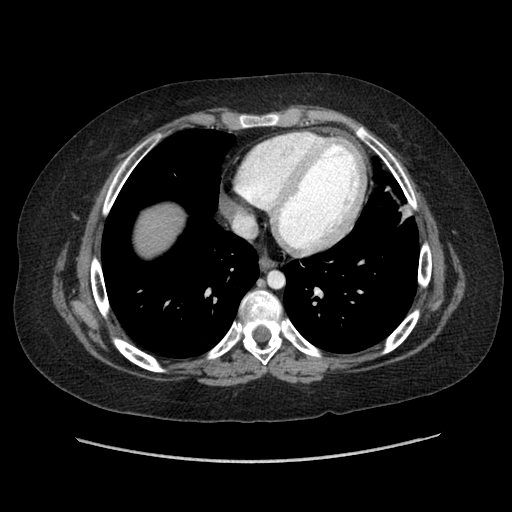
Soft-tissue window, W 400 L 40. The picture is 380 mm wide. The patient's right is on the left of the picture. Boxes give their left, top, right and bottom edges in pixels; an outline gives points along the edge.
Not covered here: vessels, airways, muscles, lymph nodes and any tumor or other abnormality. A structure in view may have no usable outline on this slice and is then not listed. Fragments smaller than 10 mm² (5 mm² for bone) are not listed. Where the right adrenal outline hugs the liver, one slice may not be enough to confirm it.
Transverse CT slice, 13 y, female, with intravenous and oral contrast.
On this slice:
- Spinal canal: outline (259, 326) (267, 327) (270, 331) (270, 337) (265, 341) (257, 341) (254, 338) (254, 332) (256, 328)
- Right lung: outline (196, 129) (217, 130) (234, 136) (221, 163) (217, 206) (212, 217) (224, 230) (242, 238) (253, 248) (259, 275) (240, 299) (229, 328) (212, 347) (198, 355) (168, 357) (135, 341) (114, 312) (102, 269) (102, 236) (122, 187) (141, 160) (173, 134) with a hole (168, 198) (187, 209) (190, 214) (187, 227) (162, 258) (150, 263) (141, 262) (129, 244) (135, 215) (142, 207) with a hole (208, 286) (212, 288) (212, 294) (205, 299) (203, 292) with a hole (213, 295) (218, 298) (215, 304) (211, 302)
- Left lung: outline (376, 160) (401, 192) (400, 197) (389, 184) (383, 189) (397, 205) (398, 224) (412, 219) (417, 228) (419, 254) (415, 293) (403, 318) (384, 338) (358, 351) (328, 351) (311, 343) (286, 312) (284, 268) (294, 260) (303, 268) (302, 260) (326, 252) (351, 232) (378, 185) (374, 178) with a hole (362, 258) (366, 262) (357, 266) (356, 263) with a hole (315, 285) (324, 292) (321, 300) (311, 297)
- Heart: outline (320, 125) (350, 132) (369, 158) (371, 191) (353, 227) (335, 243) (300, 258) (258, 250) (244, 238) (223, 228) (216, 215) (221, 179) (230, 159) (243, 146) (264, 134)
- Esophagus: outline (263, 257) (272, 258) (276, 262) (276, 266) (269, 271) (262, 271) (259, 266) (259, 260)
- Right breast: outline (202, 79) (213, 79) (218, 83) (221, 99) (216, 104) (158, 125) (112, 160) (100, 159) (88, 148) (84, 136) (85, 128) (112, 107) (154, 88)
- Left breast: outline (321, 74) (368, 82) (413, 105) (440, 134) (441, 144) (437, 154) (426, 160) (408, 157) (358, 119) (318, 105) (310, 97) (307, 84)
- Liver: outline (168, 200) (178, 204) (185, 213) (185, 220) (181, 232) (169, 247) (158, 256) (152, 259) (142, 257) (136, 252) (132, 243) (132, 234) (137, 216) (144, 208)
- Skeleton: outline (94, 260) (97, 261) (101, 269) (104, 291) (107, 297) (108, 306) (104, 315) (100, 311) (96, 303) (92, 290) (91, 266); outline (153, 133) (159, 133) (161, 137) (141, 159) (141, 161) (135, 164) (117, 192) (110, 207) (106, 212) (104, 212) (104, 204) (114, 174) (136, 145); outline (117, 339) (151, 356) (162, 370) (153, 371) (134, 363) (127, 358) (116, 346) (114, 341); outline (260, 291) (268, 293) (277, 301) (279, 305) (278, 324) (280, 326) (283, 321) (288, 320) (297, 332) (315, 348) (318, 355) (310, 355) (300, 350) (280, 329) (278, 332) (278, 337) (281, 340) (280, 344) (264, 364) (244, 345) (245, 335) (242, 330) (238, 333) (236, 341) (226, 351) (215, 357) (209, 356) (238, 319) (238, 310) (241, 303) (251, 294) with a hole (258, 325) (265, 326) (272, 335) (268, 346) (263, 350) (256, 347) (256, 343) (251, 336) (252, 330); outline (265, 114) (272, 114) (276, 116) (276, 121) (274, 123) (252, 127) (242, 126) (240, 120) (241, 117) (261, 116); outline (360, 128) (365, 132) (368, 132) (380, 142) (383, 147) (397, 159) (404, 173) (407, 176) (413, 190) (415, 196) (415, 207) (408, 201) (402, 187) (385, 161) (374, 149) (363, 142) (357, 133); outline (416, 311) (418, 313) (418, 316) (409, 333) (393, 349) (385, 352) (386, 343) (389, 336) (408, 316); outline (425, 245) (429, 249) (431, 257) (431, 271) (429, 279) (427, 283) (424, 285) (418, 280) (418, 270) (420, 265) (420, 254) (423, 246)
- Outer skin contour: outline (297, 72) (349, 76) (396, 94) (424, 113) (472, 175) (493, 224) (503, 269) (497, 327) (479, 364) (465, 377) (440, 391) (399, 403) (349, 413) (326, 413) (308, 419) (255, 423) (239, 420) (213, 423) (172, 421) (108, 411) (82, 401) (47, 379) (32, 364) (20, 344) (14, 321) (14, 295) (18, 279) (20, 214) (32, 186) (52, 157) (97, 116) (146, 90) (191, 80)